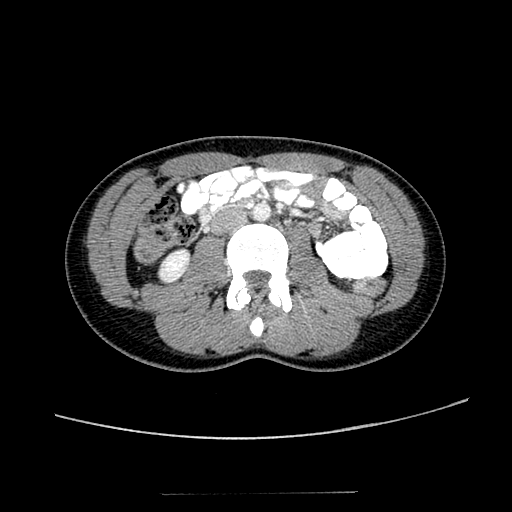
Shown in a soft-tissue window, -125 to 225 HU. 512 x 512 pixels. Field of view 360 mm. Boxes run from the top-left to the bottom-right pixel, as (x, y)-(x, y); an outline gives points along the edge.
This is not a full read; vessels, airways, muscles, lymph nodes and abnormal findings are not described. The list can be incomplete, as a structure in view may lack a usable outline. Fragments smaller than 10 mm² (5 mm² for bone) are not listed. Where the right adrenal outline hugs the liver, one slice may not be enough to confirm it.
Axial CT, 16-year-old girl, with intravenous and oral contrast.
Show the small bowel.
Outline (238, 165) (271, 166) (337, 178) (359, 204) (371, 212) (372, 219) (385, 236) (387, 262) (383, 272) (348, 278) (330, 271) (316, 249) (308, 224) (311, 221) (320, 224) (331, 221) (338, 225) (340, 220) (336, 217) (321, 218) (313, 210) (269, 198) (223, 205) (207, 223) (201, 223) (194, 213) (183, 209) (178, 191) (182, 180).
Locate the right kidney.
At (158, 248)-(189, 283).
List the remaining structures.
- Large bowel: outline (166, 192) (172, 192) (178, 197) (181, 210) (186, 215) (196, 219) (199, 231) (185, 246) (170, 249) (153, 265) (144, 265) (137, 261) (134, 255) (134, 241) (138, 222) (144, 211); (353, 276)-(387, 297)
- Bone: outline (249, 224) (271, 226) (278, 230) (286, 241) (288, 255) (285, 277) (288, 281) (292, 304) (287, 312) (281, 306) (271, 302) (269, 298) (271, 289) (268, 285) (271, 274) (261, 269) (248, 270) (242, 274) (250, 296) (249, 301) (238, 310) (227, 305) (226, 297) (233, 278) (227, 262) (228, 243) (235, 231); (250, 318)-(263, 336)
- Body surface (skin): outline (208, 136) (281, 136) (333, 144) (368, 155) (403, 177) (431, 209) (445, 250) (441, 292) (419, 332) (404, 346) (381, 359) (340, 371) (309, 371) (267, 359) (248, 359) (209, 371) (172, 371) (133, 359) (104, 341) (80, 313) (66, 278) (66, 240) (77, 210) (93, 188) (126, 161) (164, 146)